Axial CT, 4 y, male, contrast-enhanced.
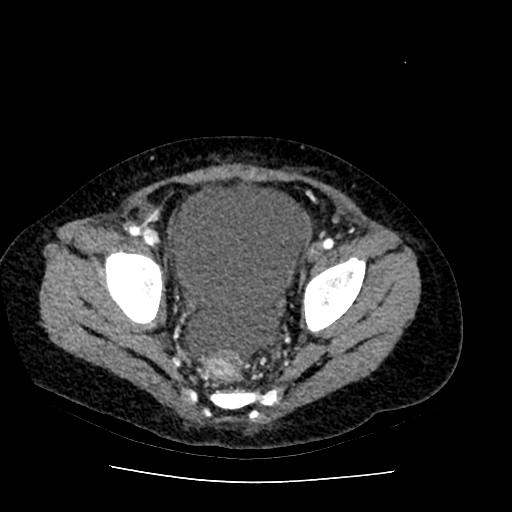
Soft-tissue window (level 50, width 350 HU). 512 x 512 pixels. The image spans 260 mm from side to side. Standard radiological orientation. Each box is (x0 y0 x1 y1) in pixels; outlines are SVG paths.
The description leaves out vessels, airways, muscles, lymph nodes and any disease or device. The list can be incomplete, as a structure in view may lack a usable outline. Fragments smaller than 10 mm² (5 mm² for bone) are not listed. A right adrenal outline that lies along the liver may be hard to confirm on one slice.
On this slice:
[{"structure": "rectum", "location": ["outline M222 346H229L233 349L245 365V373L242 379L238 384L231 388H220L214 385L208 381L201 372V365L209 353Z"]},
{"structure": "bones", "location": ["outline M118 252L142 255L149 258L159 268L162 282L160 300L155 316L148 322L140 323L126 315L108 289L106 261L112 254Z", "(192 394 195 399)", "outline M218 393H250L254 394L255 398L249 403L240 407H222L216 404L211 398L212 395Z", "(250 411 257 417)", "(262 391 275 404)", "outline M353 257L364 262L365 265L363 279L357 295L350 306L337 319L324 328L311 330L306 322L304 310V297L308 284L322 272Z"]},
{"structure": "skin surface", "location": ["outline M233 135L283 138L330 152L382 184L426 228L451 268L462 315L459 358L450 377L432 396L416 405L378 415L331 439L280 449L238 451L195 447L162 439L70 402L35 381L19 351L1 300V251L25 228L115 164L177 140Z"]}]